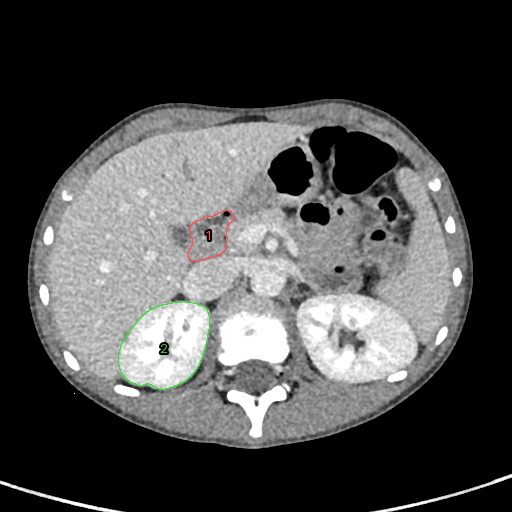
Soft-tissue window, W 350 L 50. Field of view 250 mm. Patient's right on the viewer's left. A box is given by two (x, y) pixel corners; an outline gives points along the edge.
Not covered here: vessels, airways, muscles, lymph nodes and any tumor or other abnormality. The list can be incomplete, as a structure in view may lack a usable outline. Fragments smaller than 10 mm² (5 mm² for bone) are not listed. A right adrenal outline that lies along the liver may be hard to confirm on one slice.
Transverse CT slice, male, 9 years old, contrast given.
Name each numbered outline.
1: duodenum
2: right kidney
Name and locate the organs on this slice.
- Liver: outline (245, 123) (313, 128) (276, 150) (228, 205) (215, 213) (169, 226) (173, 246) (184, 253) (188, 262) (179, 289) (165, 301) (147, 307) (135, 318) (117, 345) (118, 374) (113, 379) (100, 377) (67, 346) (52, 305) (47, 259) (56, 242) (61, 218) (93, 174) (105, 162) (134, 144) (171, 132); 70.6 cm²
- Right kidney: outline (181, 301) (200, 304) (209, 315) (207, 340) (199, 365) (185, 381) (165, 389) (130, 382) (122, 375) (118, 365) (120, 345) (126, 334) (149, 309); 14.8 cm²
- Gallbladder: (171, 224)-(190, 249)
- Duodenum: outline (223, 210) (230, 210) (234, 217) (226, 228) (225, 250) (216, 256) (199, 261) (190, 260) (187, 256) (187, 252) (192, 244) (189, 231) (190, 225) (196, 220) (212, 216); 3.9 cm²
- Pancreas: outline (271, 208) (276, 208) (283, 213) (284, 220) (281, 225) (276, 226) (267, 224) (252, 224) (244, 228) (237, 237) (242, 242) (257, 246) (259, 249) (259, 252) (257, 254) (246, 255) (235, 247) (228, 247) (227, 229) (232, 223) (243, 216); 2.8 cm²
- Stomach: outline (295, 144) (303, 145) (319, 168) (321, 174) (319, 193) (294, 207) (269, 207) (237, 218) (229, 206) (264, 169) (276, 152); 9.2 cm²
- Spinal canal: outline (252, 359) (267, 362) (270, 364) (271, 368) (271, 378) (269, 384) (264, 389) (256, 393) (243, 391) (239, 388) (237, 382) (237, 370) (239, 366) (244, 362)
- Small intestine: outline (386, 194) (395, 200) (399, 209) (399, 219) (393, 228) (370, 207) (361, 207) (357, 215) (354, 250) (363, 277) (360, 288) (355, 292) (316, 294) (296, 263) (299, 252) (286, 223) (308, 201); 15.4 cm²
- Left kidney: outline (323, 295) (360, 295) (391, 307) (404, 318) (415, 335) (417, 352) (413, 360) (402, 369) (361, 382) (341, 381) (324, 374) (310, 357) (297, 324) (300, 306) (309, 298); 19.7 cm²
- Large intestine: outline (326, 124) (339, 124) (378, 136) (399, 153) (396, 164) (368, 192) (352, 197) (340, 194) (329, 182) (324, 166) (314, 156) (307, 143) (310, 132); outline (363, 209) (373, 211) (385, 226) (402, 236) (405, 243) (405, 267) (402, 271) (381, 277) (378, 269) (358, 254) (357, 232); 16.2 cm²
- Spleen: outline (402, 168) (412, 170) (423, 183) (443, 234) (449, 259) (450, 281) (445, 314) (433, 336) (423, 343) (409, 321) (374, 288) (381, 280) (397, 276) (407, 268) (408, 244) (416, 214) (397, 182) (397, 173); 15.4 cm²
- Bones: (39, 285)-(48, 304); (43, 227)-(53, 244); (62, 191)-(71, 200); (64, 351)-(79, 370); (114, 385)-(138, 396); outline (242, 311) (250, 315) (256, 314) (266, 317) (269, 314) (271, 318) (280, 322) (285, 331) (288, 347) (286, 356) (280, 362) (270, 362) (251, 357) (236, 364) (226, 365) (219, 359) (219, 355) (224, 352) (221, 346) (220, 327) (227, 319); outline (276, 386) (281, 386) (285, 390) (286, 396) (282, 400) (275, 400) (269, 404) (262, 419) (261, 434) (257, 437) (254, 437) (249, 432) (252, 427) (252, 424) (245, 410) (237, 402) (230, 401) (227, 397) (227, 394) (230, 390) (233, 389) (244, 392) (254, 398) (253, 403) (255, 406) (257, 406) (259, 403) (259, 398) (264, 393); (388, 370)-(406, 381); (429, 179)-(440, 190); (435, 327)-(447, 344); (445, 217)-(455, 232); (452, 268)-(461, 285)
- Skin surface: outline (327, 98) (360, 102) (397, 119) (436, 158) (453, 187) (469, 235) (473, 276) (461, 332) (439, 369) (403, 401) (360, 425) (309, 441) (256, 449) (188, 441) (152, 431) (108, 411) (75, 388) (44, 349) (28, 299) (28, 259) (34, 229) (52, 188) (65, 170) (106, 130) (149, 106) (184, 102) (262, 107)